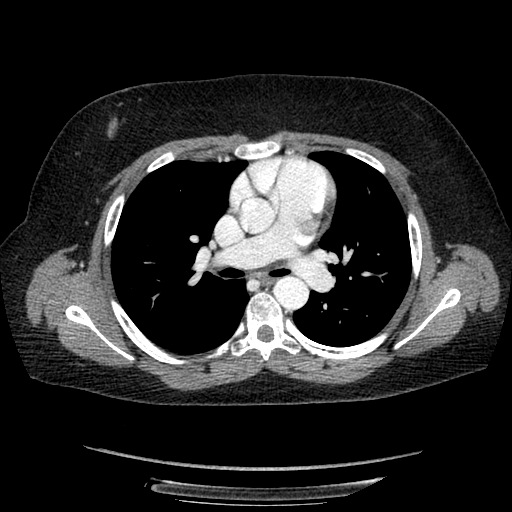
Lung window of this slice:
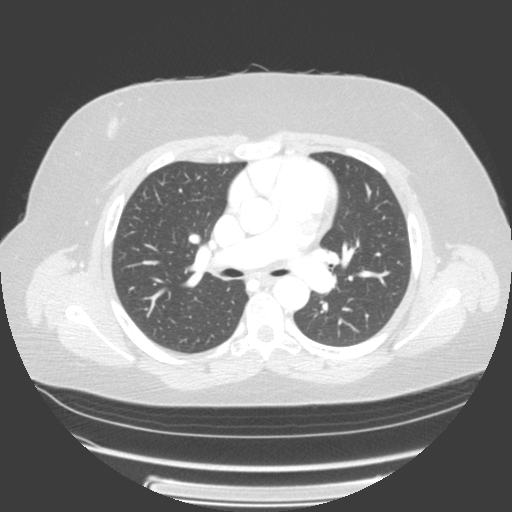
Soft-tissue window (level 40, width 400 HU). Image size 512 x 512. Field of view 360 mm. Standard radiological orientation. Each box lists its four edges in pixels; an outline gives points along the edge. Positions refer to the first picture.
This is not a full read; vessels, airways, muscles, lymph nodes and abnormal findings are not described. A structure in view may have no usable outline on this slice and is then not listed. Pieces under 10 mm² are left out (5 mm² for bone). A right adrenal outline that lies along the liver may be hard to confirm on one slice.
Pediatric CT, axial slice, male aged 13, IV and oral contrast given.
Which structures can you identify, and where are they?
The spinal canal is at left=257, top=325, right=273, bottom=342. The right lung is at outline (181, 161) (244, 164) (229, 184) (227, 204) (213, 225) (209, 238) (197, 248) (193, 262) (185, 269) (191, 272) (185, 284) (193, 288) (206, 273) (223, 280) (242, 280) (247, 300) (233, 332) (218, 345) (196, 353) (175, 351) (153, 341) (126, 312) (112, 276) (112, 246) (126, 203) (149, 174) with a hole (191, 233) (200, 237) (199, 244) (192, 244) (187, 239) with a hole (161, 289) (163, 291) (150, 311) (149, 297); left=221, top=268, right=241, bottom=277. Left lung at outline (317, 152) (350, 156) (376, 170) (397, 199) (407, 227) (411, 266) (407, 288) (387, 322) (370, 337) (352, 345) (327, 345) (315, 341) (305, 335) (294, 320) (294, 313) (306, 305) (311, 292) (327, 294) (336, 286) (336, 275) (332, 270) (338, 265) (344, 268) (356, 249) (344, 243) (339, 255) (320, 245) (322, 237) (332, 226) (338, 204) (338, 185) (332, 172) (313, 158) with a hole (364, 269) (388, 273) (382, 277) (382, 283) (374, 276) (360, 276) (358, 274) with a hole (321, 301) (328, 303) (324, 312) (321, 311). Heart at outline (282, 154) (302, 156) (323, 166) (333, 180) (335, 200) (330, 220) (311, 248) (289, 261) (266, 264) (248, 257) (235, 245) (228, 226) (228, 202) (235, 179) (247, 166) (262, 158). The esophagus is at left=260, top=277, right=275, bottom=286. The bones are at outline (71, 305) (76, 305) (81, 308) (87, 314) (96, 329) (109, 342) (130, 355) (133, 359) (131, 360) (113, 349) (89, 326) (74, 322) (69, 319) (65, 311); outline (121, 196) (123, 202) (117, 220) (117, 224) (115, 226) (113, 236) (109, 242) (106, 243) (104, 234) (108, 212) (116, 199); outline (112, 302) (116, 303) (122, 309) (143, 336) (153, 346) (169, 357) (182, 362) (170, 363) (167, 361) (160, 361) (140, 348) (129, 337) (118, 321) (114, 313); outline (169, 152) (173, 157) (170, 161) (150, 171) (148, 170) (148, 167) (155, 160); left=216, top=343, right=227, bottom=354; outline (261, 293) (272, 297) (279, 305) (282, 315) (283, 332) (294, 340) (284, 339) (282, 344) (298, 350) (295, 353) (291, 353) (281, 347) (276, 347) (270, 351) (267, 359) (264, 359) (260, 351) (255, 348) (247, 349) (239, 355) (232, 352) (232, 344) (242, 340) (248, 334) (248, 306) (253, 301) (253, 298) with a hole (262, 324) (269, 325) (273, 330) (274, 338) (269, 342) (260, 341) (256, 337) (257, 330); left=236, top=324, right=243, bottom=334; left=237, top=142, right=279, bottom=158; outline (286, 320) (289, 320) (295, 328) (308, 339) (318, 344) (333, 348) (346, 348) (356, 346) (383, 335) (384, 338) (375, 348) (360, 356) (345, 359) (326, 358) (316, 353) (312, 353) (310, 350) (304, 347) (288, 331) (286, 328); outline (350, 149) (365, 152) (375, 159) (379, 160) (384, 170) (381, 171) (369, 163) (349, 153) (347, 150); outline (452, 288) (455, 288) (460, 293) (458, 301) (453, 306) (440, 310) (414, 336) (398, 347) (395, 347) (397, 343) (410, 335) (433, 312) (447, 293) (447, 291); left=408, top=214, right=422, bottom=274. Skin surface: outline (242, 74) (355, 76) (379, 80) (415, 92) (451, 122) (485, 172) (510, 226) (510, 294) (491, 353) (480, 369) (429, 387) (379, 399) (296, 405) (140, 403) (52, 385) (29, 372) (14, 338) (1, 294) (0, 243) (23, 219) (38, 171) (62, 128) (83, 107) (117, 90) (151, 82) (209, 80).